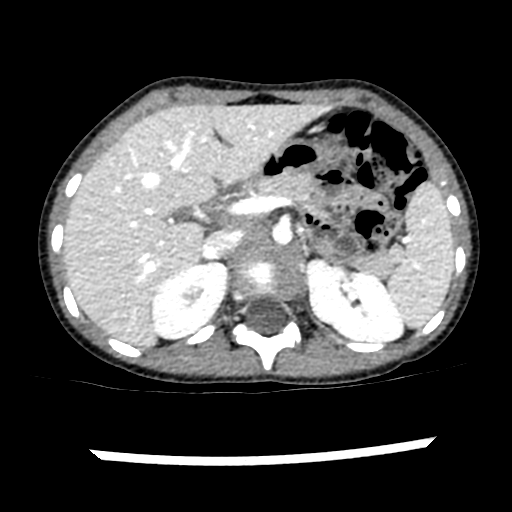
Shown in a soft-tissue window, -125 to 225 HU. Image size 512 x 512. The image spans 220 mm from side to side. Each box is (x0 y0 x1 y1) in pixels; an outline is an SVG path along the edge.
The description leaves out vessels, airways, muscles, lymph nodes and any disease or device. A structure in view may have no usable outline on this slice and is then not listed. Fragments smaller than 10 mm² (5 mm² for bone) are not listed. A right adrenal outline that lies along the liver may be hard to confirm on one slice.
Axial CT image, 3-year-old girl, contrast-enhanced.
Outlined structures:
- Spinal canal: (246 298 284 333)
- Liver: outline M252 105H323L331 108L271 149L252 175L229 186L215 178L214 194L165 216L168 226L194 222L202 227L200 259L171 274L156 287L150 307L155 343L141 346L112 335L81 308L72 292L65 265L68 215L86 174L129 128L157 112L179 106Z
- Spleen: outline M424 183L433 184L443 200L451 234L452 263L449 285L438 307L423 324L411 327L392 299L389 283L402 263L409 240L406 210L414 193Z
- Stomach: (278 135 343 170)
- Pancreas: (258 172 311 200); outline M395 245H399L402 247L403 256L401 261L385 279L358 269L352 265V262L355 260L375 256Z
- Duodenum: (261 151 283 177)
- Small intestine: outline M320 167H335L345 171L360 187L382 194L388 202L386 208L360 206L353 212L350 227L360 241L361 253L347 263L336 264L319 254L310 243L300 217L299 205L310 197L313 175Z
- Large intestine: outline M347 109L361 110L395 127L415 145L428 171V178L411 194L401 224L387 246L371 255L364 252L362 241L353 228L354 215L362 208L385 211L390 207V201L382 192L357 182L342 162L344 140L338 134L324 130L329 116Z
- Right kidney: outline M210 262L223 265L227 272L225 290L214 313L203 325L186 335L176 338L159 335L153 322V302L158 287L182 270Z
- Left kidney: outline M315 260L376 277L401 318L402 333L386 341L355 340L320 319L312 308L308 288V265Z
- Bones: (51 225 63 251); (63 287 78 316); (65 174 81 196); (109 339 139 356); (188 325 213 343); outline M291 322L296 325L300 339L299 341H295L292 347H283L280 349L273 357L268 369L264 367L259 353L251 346L238 343L233 332L234 329L241 324L248 330L254 331L263 337L270 338L282 333L284 328Z; (247 263 270 284); (347 341 382 352); (422 311 443 333); (446 195 460 215); (455 247 465 272)
- Skin surface: outline M180 76L268 83L360 80L399 98L433 129L465 178L475 207L479 236L477 271L469 300L451 332L438 346L393 371L344 387L307 388L277 383L181 385L147 379L115 367L90 353L68 333L48 299L39 265V224L50 186L76 145L110 111L138 90L157 81Z